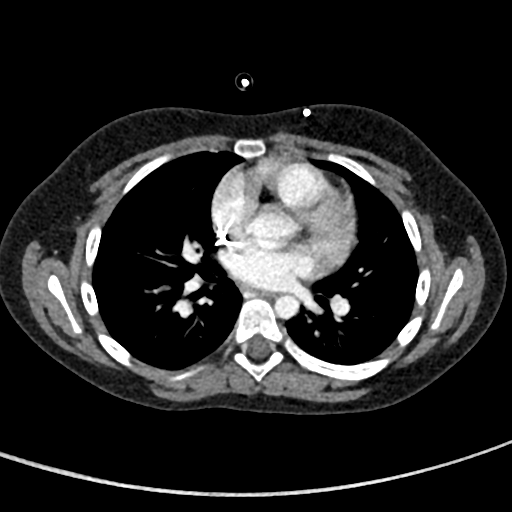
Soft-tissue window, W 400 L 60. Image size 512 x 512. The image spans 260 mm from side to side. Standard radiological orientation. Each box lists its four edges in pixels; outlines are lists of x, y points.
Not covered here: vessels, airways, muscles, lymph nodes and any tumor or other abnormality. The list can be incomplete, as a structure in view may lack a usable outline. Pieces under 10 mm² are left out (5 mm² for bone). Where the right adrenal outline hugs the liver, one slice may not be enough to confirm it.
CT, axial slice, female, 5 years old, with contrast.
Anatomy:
Right lung: outline (198, 152) (230, 152) (240, 158) (223, 174) (213, 190) (209, 211) (215, 240) (214, 250) (208, 254) (238, 290) (241, 304) (231, 330) (215, 349) (188, 365) (169, 369) (137, 358) (111, 335) (98, 306) (93, 271) (102, 232) (120, 201) (156, 169) with a hole (186, 234) (206, 250) (199, 264) (190, 264) (180, 255) with a hole (195, 271) (214, 285) (211, 289) (202, 289) (213, 303) (197, 306) (189, 318) (183, 319) (171, 311) (171, 306) (183, 282) with a hole (163, 284) (171, 289) (157, 294) (152, 291). Heart at outline (276, 156) (304, 160) (341, 178) (351, 190) (357, 216) (355, 240) (345, 261) (320, 279) (291, 287) (257, 286) (234, 276) (225, 263) (212, 224) (214, 194) (224, 176) (244, 162). The esophagus is at left=241, top=284, right=281, bottom=298. Spinal canal at outline (256, 336) (264, 338) (269, 347) (269, 353) (262, 359) (254, 358) (248, 352) (248, 345) (250, 341). The left lung is at outline (327, 164) (348, 170) (390, 201) (401, 219) (417, 267) (413, 304) (405, 324) (378, 354) (352, 364) (333, 363) (309, 353) (295, 342) (286, 326) (301, 312) (316, 318) (329, 314) (336, 322) (342, 322) (351, 308) (348, 299) (339, 293) (319, 299) (314, 290) (318, 281) (343, 266) (359, 241) (355, 196) (341, 175) (324, 167). Bones at outline (52, 275) (54, 275) (58, 279) (66, 303) (75, 322) (80, 329) (78, 333) (74, 331) (70, 319) (61, 302) (48, 288) (48, 280); left=81, top=282, right=97, bottom=314; left=86, top=228, right=100, bottom=265; outline (101, 334) (114, 340) (128, 353) (128, 365) (118, 361) (105, 349) (99, 339) (99, 336); outline (164, 156) (167, 158) (162, 163) (144, 175) (128, 190) (125, 192) (124, 191) (128, 182) (142, 167); outline (241, 140) (261, 142) (263, 145) (263, 152) (258, 155) (252, 155) (248, 157) (237, 153) (235, 151) (235, 146); outline (275, 352) (280, 353) (282, 358) (278, 363) (269, 369) (259, 380) (256, 379) (235, 359) (236, 354) (240, 353) (244, 355) (250, 364) (254, 366) (262, 366) (270, 359) (270, 357); outline (253, 299) (263, 300) (273, 311) (275, 323) (281, 334) (281, 338) (278, 341) (265, 337) (259, 331) (242, 342) (239, 342) (236, 339) (236, 330) (239, 324) (242, 308) (246, 302); outline (288, 340) (292, 345) (306, 354) (331, 364) (354, 366) (385, 359) (387, 360) (387, 363) (381, 369) (367, 377) (356, 380) (340, 379) (311, 370) (302, 365) (288, 350) (286, 346) (286, 342); outline (330, 155) (340, 156) (355, 162) (370, 175) (374, 182) (371, 183) (341, 163) (329, 159); left=398, top=317, right=421, bottom=345; outline (404, 212) (408, 212) (413, 217) (417, 226) (420, 238) (419, 250) (417, 250) (414, 247) (404, 225) (402, 215); left=416, top=270, right=430, bottom=305; outline (458, 269) (461, 271) (463, 277) (462, 283) (446, 304) (438, 326) (436, 328) (432, 328) (432, 325) (442, 305) (448, 286) (454, 276) (454, 273). The skin surface is at outline (321, 103) (370, 108) (411, 130) (480, 201) (503, 247) (509, 274) (493, 320) (458, 362) (422, 390) (393, 405) (358, 413) (297, 415) (230, 409) (157, 409) (116, 397) (82, 379) (42, 350) (1, 306) (1, 230) (25, 197) (73, 149) (102, 126) (127, 114) (157, 107) (252, 114).